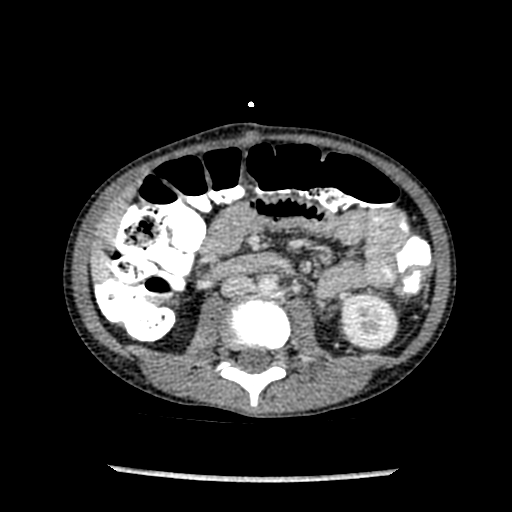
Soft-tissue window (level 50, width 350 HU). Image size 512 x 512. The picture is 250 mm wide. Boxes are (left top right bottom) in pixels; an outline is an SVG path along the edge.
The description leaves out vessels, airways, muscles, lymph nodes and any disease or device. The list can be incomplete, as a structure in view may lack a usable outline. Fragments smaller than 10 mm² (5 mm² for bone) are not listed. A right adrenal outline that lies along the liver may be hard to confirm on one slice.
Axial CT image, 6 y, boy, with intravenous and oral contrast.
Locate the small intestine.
Outline M271 196L300 198L337 215L370 209L391 211L405 236L404 244L395 254L397 268L393 282L383 288L371 285L351 287L321 299L315 291L318 276L338 262L362 263L367 245L361 240L343 243L304 229L249 231L236 248L220 255H211L201 249L224 209L244 200Z; outline M260 252L274 253L283 256L293 266L295 275H288L283 270L269 265H257L241 269L232 273L224 272L221 269V265L224 262L248 254Z.
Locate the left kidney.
Outline M354 295L376 297L391 306L395 313L397 326L395 333L388 341L379 346L368 348L354 343L346 336L341 319L342 303L344 299Z.
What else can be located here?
Liver: outline M132 183L135 185L117 229L107 272L100 282H95L91 273V254L96 230L102 216L109 206Z
Large intestine: outline M266 141H293L330 147L380 166L400 187L412 222L431 244L432 271L421 289L416 295H400L395 291L400 269L399 254L409 237L399 215L391 207L372 205L338 211L295 192H277L238 199L224 206L207 227L199 244L168 332L155 342L129 337L119 323L110 322L105 317L96 303L95 288L110 273L122 223L144 177L176 156Z
Bones: outline M223 362L228 363L230 367L237 368L240 371H243L248 374H260L271 367L277 366L285 371V375L279 379H275L267 383L259 392L257 397V403L253 406L250 401V393L244 387L236 381L230 380L222 376L221 370L218 369V366Z; outline M252 300L273 302V304L280 308L286 315L290 330L287 339L280 347L270 348L258 343L249 345L242 342L241 336L233 327L234 311L239 310L243 304Z
Skin surface: outline M238 122L319 130L354 140L406 168L439 205L455 250L457 277L451 311L439 338L421 362L382 393L355 405L318 415L277 419L244 417L206 407L181 405L151 395L105 367L80 338L66 305L62 274L70 233L88 199L105 180L127 164L200 132Z